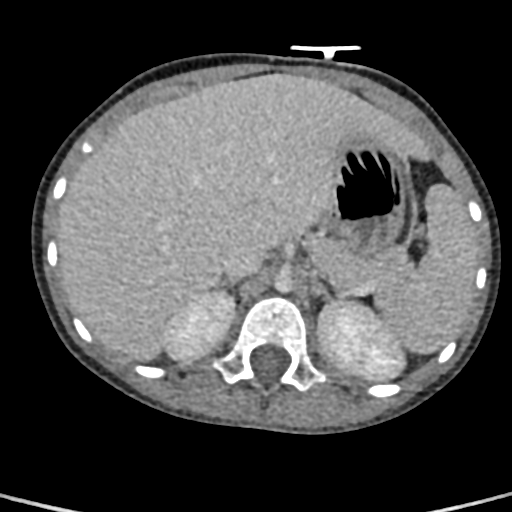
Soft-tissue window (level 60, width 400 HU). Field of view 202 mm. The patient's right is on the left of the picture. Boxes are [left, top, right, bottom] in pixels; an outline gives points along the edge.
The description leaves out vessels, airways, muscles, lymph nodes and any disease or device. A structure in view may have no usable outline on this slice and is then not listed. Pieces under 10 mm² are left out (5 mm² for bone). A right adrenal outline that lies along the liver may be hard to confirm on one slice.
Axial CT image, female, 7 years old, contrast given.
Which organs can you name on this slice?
Liver, right kidney, spinal canal, pancreas, left adrenal gland, left kidney, stomach, spleen and large intestine.
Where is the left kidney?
Outline 339,300 369,306 390,330 404,353 404,366 399,374 387,380 366,379 338,367 330,360 320,344 318,319 327,304; about 8.0 cm² on this slice.
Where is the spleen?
Outline 434,184 445,184 460,197 475,234 476,263 469,303 459,328 438,349 421,354 411,351 401,342 384,320 382,311 400,292 427,250 424,201; about 14.6 cm² on this slice.
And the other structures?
- Liver: outline 269,74 310,78 355,94 407,127 424,146 429,159 406,155 370,133 355,132 343,136 335,147 331,191 313,226 261,253 231,253 213,287 187,299 168,315 161,332 161,350 154,357 140,360 114,349 82,320 64,283 59,224 64,197 73,176 100,143 134,114 211,86; about 84.0 cm² on this slice
- Right kidney: outline 211,292 224,292 233,299 233,317 225,336 216,347 198,359 181,361 171,357 166,351 163,339 168,320 189,300; about 5.6 cm² on this slice
- Spinal canal: [251, 346, 288, 377]
- Pancreas: outline 312,235 338,239 359,254 401,248 407,253 411,269 390,301 383,306 377,306 373,301 378,284 376,280 342,290 319,270 307,247 307,240; about 6.4 cm² on this slice
- Left adrenal gland: [311, 275, 330, 299]
- Stomach: outline 358,134 372,136 387,147 399,166 403,181 401,228 389,244 372,251 354,249 343,236 328,228 337,149 344,138; about 11.2 cm² on this slice
- Large intestine: [413, 166, 424, 187]
- Skeleton: [48, 242, 56, 265]; [54, 178, 65, 198]; [74, 319, 91, 341]; [136, 366, 163, 377]; outline 271,298 281,298 294,305 299,312 304,324 305,349 309,361 316,369 321,370 325,377 314,387 300,390 281,380 292,362 292,357 283,346 272,343 261,343 251,350 249,364 253,376 250,378 241,378 230,383 214,366 215,360 225,358 234,349 251,309 259,302; [369, 385, 399, 397]; [439, 342, 455, 362]; [469, 202, 480, 220]; [476, 268, 485, 287]
- Outer skin contour: outline 216,52 282,54 304,62 321,60 341,65 362,64 384,72 412,88 429,103 479,171 495,209 501,242 501,271 493,311 479,344 461,370 434,395 405,413 369,427 325,435 298,435 202,423 149,407 119,391 85,367 58,336 38,290 30,251 34,200 52,157 66,137 99,104 135,76 165,62